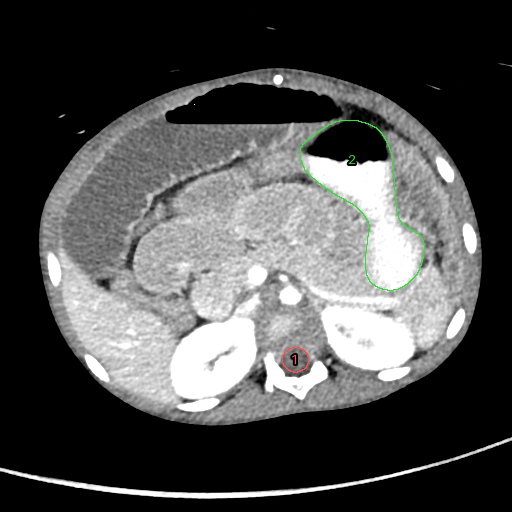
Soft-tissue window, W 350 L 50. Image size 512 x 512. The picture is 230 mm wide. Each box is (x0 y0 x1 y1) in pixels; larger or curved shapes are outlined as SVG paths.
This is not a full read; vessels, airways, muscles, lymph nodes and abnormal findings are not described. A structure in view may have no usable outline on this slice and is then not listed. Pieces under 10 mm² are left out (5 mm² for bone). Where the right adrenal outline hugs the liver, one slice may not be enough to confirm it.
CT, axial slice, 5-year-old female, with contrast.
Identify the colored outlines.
1: vertebral canal
2: stomach
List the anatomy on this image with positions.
The vertebral canal is at (282 347 308 372). Liver: outline M59 252L95 286L155 315L171 330L175 347L169 361V382L178 402L155 399L126 387L82 343L66 309Z. The spleen is at outline M443 298H448L453 304L447 323L438 339L429 347L422 349L419 347L416 341L412 328V321Z. The stomach is at outline M339 120L365 122L382 133L392 157L398 217L423 240V258L417 274L398 289H382L369 281L365 270L367 220L354 205L312 178L300 160L302 144L328 124Z. Pancreas at outline M266 245L291 248L335 272L361 271L371 286L384 292L399 291L410 285L423 270L432 268L439 275L443 295L406 322L390 307L348 306L322 299L308 288L293 269L279 261L252 265L247 271L248 284L239 289L234 288L225 269L253 249Z. Duodenum at (190 274 232 320). The small bowel is at outline M246 80L320 90L337 99L346 112L305 138L291 139L263 151L240 155L225 165L158 192L148 210L131 229L124 261L107 279L90 277L76 267L60 244V213L71 190L103 148L130 126L164 108L209 88Z; outline M234 165L253 186L282 181L311 183L356 210L366 225L363 267L343 271L333 269L282 237L268 241L247 239L243 242V252L237 258L221 267L192 273L175 292L160 294L143 286L133 272L134 250L144 233L169 218L168 200L172 194L193 180Z; outline M396 172L402 174L410 180L422 193L433 220L435 232L434 239H430L423 235L401 219L398 210L395 177Z. Large bowel: outline M122 267L130 271L138 286L149 296L154 298L182 297L188 300L196 317L195 323L182 337L179 338L168 324L154 312L112 291V278L118 269Z; (132 200 165 239); (243 142 301 183); outline M388 131L411 144L422 154L451 201L459 225L464 256L463 284L457 302L446 294L442 272V239L428 200L421 188L396 166L387 136Z. Right kidney: outline M237 318H248L254 325L255 357L244 376L216 395L191 398L178 394L171 379V364L179 344L204 325Z. Left kidney: outline M328 306L362 309L399 320L413 337L412 354L403 363L384 369H365L343 360L332 348L322 324L321 313Z. Bone at (48 253 61 285); (85 354 108 381); (178 397 218 411); outline M269 352L273 354L274 361L283 371L286 377L298 378L309 373L312 366L317 361L323 364L327 371V376L321 381L314 384L301 399L275 385L272 386L273 389L271 391H268L266 389L267 370L264 358Z; (378 367 409 380); (436 157 454 181); (446 309 464 338); (463 223 476 253). Body surface (skin) at outline M273 69L322 74L369 88L400 105L438 139L464 180L479 227L482 262L477 301L465 334L447 358L424 377L386 397L344 409L300 413L221 428L177 425L145 413L113 395L90 375L66 343L52 315L42 280L38 247L42 209L58 176L78 149L121 114L173 90L228 82Z.